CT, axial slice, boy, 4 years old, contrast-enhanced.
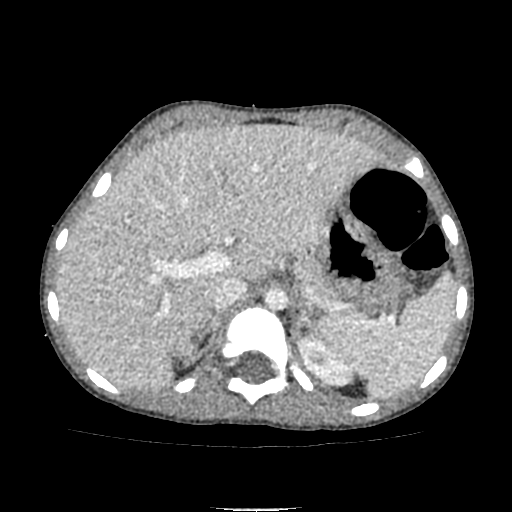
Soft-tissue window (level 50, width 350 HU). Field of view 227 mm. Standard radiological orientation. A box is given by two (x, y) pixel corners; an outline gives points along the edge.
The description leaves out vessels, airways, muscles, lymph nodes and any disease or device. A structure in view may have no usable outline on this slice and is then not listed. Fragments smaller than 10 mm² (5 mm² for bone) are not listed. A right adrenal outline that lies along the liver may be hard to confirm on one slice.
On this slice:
The liver is at outline (246, 124) (283, 125) (337, 134) (369, 146) (394, 166) (376, 163) (362, 168) (328, 208) (316, 238) (282, 252) (262, 278) (229, 277) (223, 281) (214, 293) (210, 315) (202, 327) (173, 345) (171, 366) (174, 373) (169, 383) (142, 387) (106, 377) (79, 356) (62, 319) (60, 276) (74, 230) (126, 166) (151, 146) (185, 132); about 93.1 cm² on this slice. Right kidney: (175, 339)-(197, 356). Right adrenal gland: outline (215, 316) (218, 316) (218, 324) (213, 342) (196, 361) (186, 366) (184, 362) (185, 359) (188, 356) (198, 352) (209, 342) (212, 335) (211, 331) (206, 333) (201, 341) (200, 336) (207, 325). Spinal canal at outline (247, 353) (262, 354) (269, 360) (271, 365) (271, 374) (267, 379) (258, 383) (253, 383) (246, 381) (238, 376) (234, 369) (235, 363) (239, 357). The pancreas is at outline (305, 256) (314, 258) (318, 261) (329, 284) (337, 294) (338, 299) (328, 300) (300, 280) (295, 269) (295, 264) (300, 258); about 2.0 cm² on this slice. Left adrenal gland: (296, 310)-(313, 337). The left kidney is at outline (305, 335) (313, 335) (319, 338) (348, 365) (352, 374) (350, 381) (342, 385) (328, 383) (317, 377) (306, 366) (302, 359) (298, 345) (300, 339); about 3.3 cm² on this slice. The spleen is at outline (445, 270) (453, 276) (454, 302) (449, 328) (439, 351) (427, 368) (403, 390) (385, 398) (370, 395) (367, 382) (320, 335) (316, 322) (327, 314) (349, 310) (375, 318) (382, 324) (396, 326) (405, 305) (422, 295); about 17.3 cm² on this slice. Stomach: outline (334, 206) (343, 209) (405, 277) (410, 288) (402, 300) (390, 306) (369, 304) (345, 297) (333, 286) (324, 267) (321, 239) (324, 222); about 10.6 cm² on this slice. Large intestine at outline (372, 166) (401, 170) (417, 180) (425, 190) (431, 213) (445, 235) (451, 257) (439, 272) (422, 274) (407, 269) (350, 212) (348, 190) (356, 177); about 13.9 cm² on this slice. Skeleton: (48, 292)-(59, 320); (56, 229)-(68, 250); (87, 368)-(117, 393); (92, 173)-(110, 196); (175, 378)-(194, 392); outline (248, 308) (260, 308) (272, 313) (278, 319) (283, 329) (288, 352) (284, 369) (286, 385) (275, 393) (264, 394) (253, 403) (240, 392) (229, 389) (230, 380) (239, 378) (248, 384) (258, 385) (275, 379) (280, 375) (280, 371) (271, 358) (256, 349) (249, 349) (231, 357) (224, 354) (223, 349) (230, 341) (227, 333) (232, 320) (237, 314); (291, 365)-(312, 390); (352, 403)-(378, 416); (405, 158)-(423, 177); (421, 356)-(445, 387); (441, 215)-(457, 244); (455, 287)-(467, 317). The outer skin contour is at outline (190, 100) (265, 108) (315, 104) (354, 106) (383, 120) (421, 153) (457, 216) (473, 275) (473, 314) (467, 341) (453, 372) (432, 396) (407, 413) (371, 427) (347, 431) (294, 431) (257, 425) (186, 424) (141, 415) (96, 397) (70, 374) (48, 338) (40, 309) (40, 274) (50, 234) (90, 175) (139, 121) (158, 108).